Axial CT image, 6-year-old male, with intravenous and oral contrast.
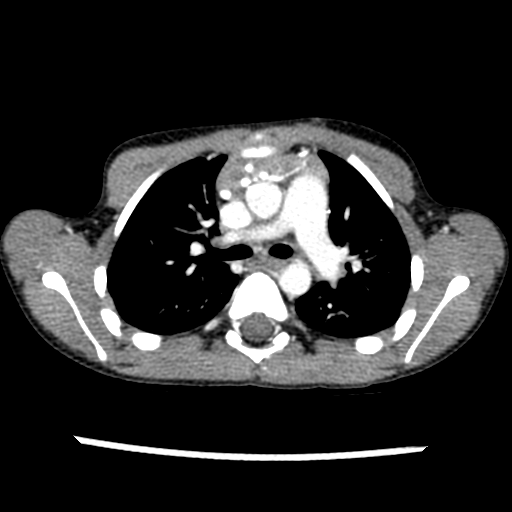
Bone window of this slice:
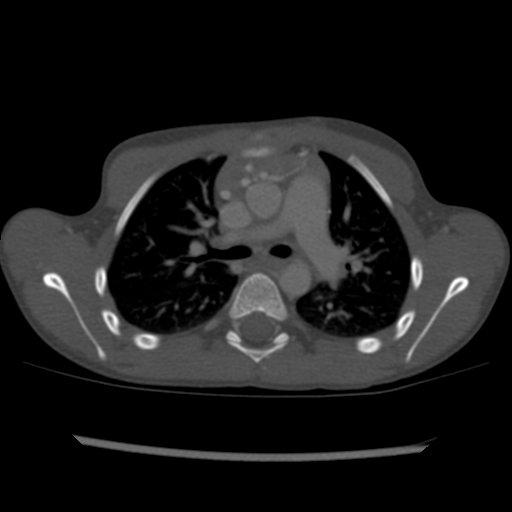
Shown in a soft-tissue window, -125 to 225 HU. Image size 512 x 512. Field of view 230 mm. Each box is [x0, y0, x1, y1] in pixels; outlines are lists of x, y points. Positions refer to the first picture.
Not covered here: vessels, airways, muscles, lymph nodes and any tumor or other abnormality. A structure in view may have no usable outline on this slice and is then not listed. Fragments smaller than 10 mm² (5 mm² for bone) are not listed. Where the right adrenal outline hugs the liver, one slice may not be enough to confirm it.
Anatomy:
- Spinal canal: [243, 314, 271, 341]
- Right lung: outline 218,156 223,156 224,161 214,183 217,217 200,217 200,231 207,236 215,226 216,231 209,236 214,248 225,250 244,245 251,250 247,257 226,262 229,270 237,276 229,299 208,320 183,331 154,333 132,325 119,313 108,289 107,275 112,253 129,218 151,186 166,172 195,158 211,160 with a hole 194,240 201,242 206,249 196,258 188,253; 31.6 cm²
- Left lung: outline 321,151 341,158 365,179 396,219 408,247 409,287 397,318 391,325 370,334 339,337 324,333 306,323 295,308 297,299 316,284 325,282 335,288 349,272 358,272 363,267 361,259 351,252 348,245 338,245 330,236 330,178 319,155; 23.6 cm²
- Thymus: outline 235,155 242,160 243,168 240,173 230,183 218,189 216,187 216,180 218,175 223,165 232,156; outline 310,153 315,154 322,162 328,176 326,180 305,165 298,165 283,172 269,172 259,167 259,163 264,158 269,156 292,155 299,157; 3.2 cm²
- Esophagus: [258, 255, 283, 269]
- Bones: outline 48,271 54,271 62,277 83,322 89,332 104,351 106,355 105,359 101,359 98,356 95,345 78,321 77,316 70,303 57,290 49,288 44,285 42,281 42,276; [94, 266, 106, 296]; [101, 308, 120, 336]; outline 157,172 158,174 138,200 122,228 116,235 114,232 115,227 118,218 126,204 142,183; [132, 333, 159, 350]; [205, 321, 215, 329]; outline 256,272 265,274 273,281 287,315 284,319 278,320 267,316 263,312 253,311 237,318 235,321 238,323 237,332 241,339 241,344 247,348 266,349 274,345 273,340 278,334 284,332 289,337 287,343 281,349 258,362 255,362 248,355 230,345 226,339 226,334 230,330 236,330 234,320 229,314 235,291 248,276; [242, 146, 272, 156]; outline 351,155 355,156 363,163 382,185 391,200 391,207 384,201 367,179 348,161 348,158; [356, 336, 382, 354]; [393, 309, 415, 340]; outline 457,275 465,276 469,280 468,286 463,291 454,296 440,310 424,336 417,344 409,361 407,362 405,358 408,350 443,299 449,283; [411, 256, 423, 290]
- Skin surface: outline 302,117 346,120 384,134 409,155 436,198 483,214 510,241 510,271 483,322 455,352 415,375 357,389 182,387 135,383 96,373 62,355 32,327 1,277 1,226 28,210 76,214 87,209 98,196 109,156 118,146 134,137 188,126